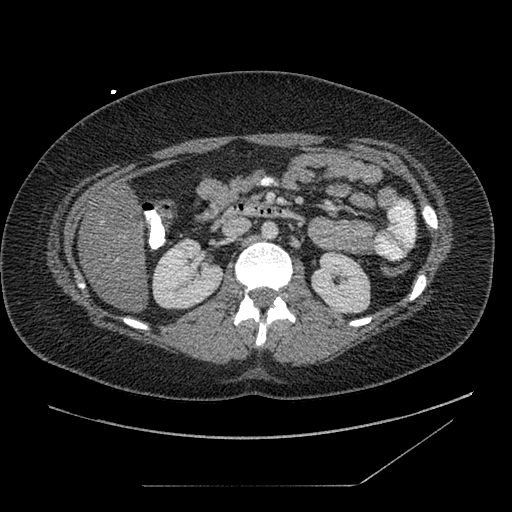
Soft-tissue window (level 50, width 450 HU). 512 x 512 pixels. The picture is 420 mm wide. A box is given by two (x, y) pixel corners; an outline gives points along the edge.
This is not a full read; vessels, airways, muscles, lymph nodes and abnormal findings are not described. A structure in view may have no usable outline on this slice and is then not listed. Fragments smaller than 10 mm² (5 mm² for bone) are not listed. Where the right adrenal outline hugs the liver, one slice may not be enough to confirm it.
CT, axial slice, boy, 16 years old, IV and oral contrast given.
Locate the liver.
Outline (115, 179) (129, 184) (141, 211) (148, 299) (145, 308) (135, 313) (115, 307) (95, 291) (82, 264) (77, 242) (82, 214) (92, 194).
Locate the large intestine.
At (142, 197)-(178, 250); (379, 260)-(411, 278).
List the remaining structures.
Right kidney: outline (183, 237) (193, 238) (198, 242) (203, 254) (221, 269) (221, 280) (217, 287) (198, 303) (184, 309) (167, 309) (156, 302) (152, 292) (152, 280) (160, 258)
Small intestine: outline (311, 150) (343, 152) (377, 165) (388, 182) (412, 202) (417, 236) (406, 257) (392, 260) (374, 253) (325, 249) (314, 243) (308, 233) (308, 224) (316, 217) (363, 220) (377, 225) (385, 218) (358, 193) (316, 179) (297, 189) (254, 187) (214, 218) (200, 219) (207, 206) (206, 203) (199, 206) (195, 203) (201, 173) (223, 183) (258, 171) (282, 175) (294, 156)
Duodenum: outline (242, 200) (260, 202) (283, 208) (297, 214) (303, 220) (297, 221) (289, 217) (279, 215) (235, 215) (226, 219) (215, 231) (212, 231) (210, 229) (211, 225) (223, 213) (233, 204)
Spinal canal: (251, 286)-(274, 306)
Left kidney: outline (327, 251) (337, 252) (351, 258) (366, 274) (369, 280) (370, 301) (364, 310) (354, 314) (341, 312) (324, 301) (313, 288) (311, 283) (312, 276) (319, 267) (321, 254)
Bones: (126, 319)-(145, 328); outline (246, 297) (252, 301) (259, 313) (259, 316) (256, 320) (248, 318) (236, 323) (234, 319) (238, 312) (240, 304); (236, 242)-(291, 289); (256, 325)-(265, 344); outline (277, 298) (280, 298) (284, 302) (287, 309) (294, 318) (292, 321) (289, 319) (277, 319) (271, 322) (268, 321) (268, 311) (273, 306) (274, 301); (352, 318)-(368, 325); outline (421, 276) (425, 279) (425, 284) (421, 292) (417, 296) (412, 298) (410, 296) (414, 289) (414, 286); (424, 207)-(437, 227)
Skin surface: outline (238, 70) (305, 74) (389, 100) (438, 131) (470, 165) (485, 192) (493, 220) (493, 273) (489, 296) (475, 328) (443, 360) (392, 383) (347, 395) (306, 401) (244, 395) (211, 403) (189, 403) (133, 395) (84, 379) (46, 363) (20, 339) (8, 316) (1, 291) (1, 232) (14, 198) (43, 154) (73, 125) (114, 98) (177, 78)